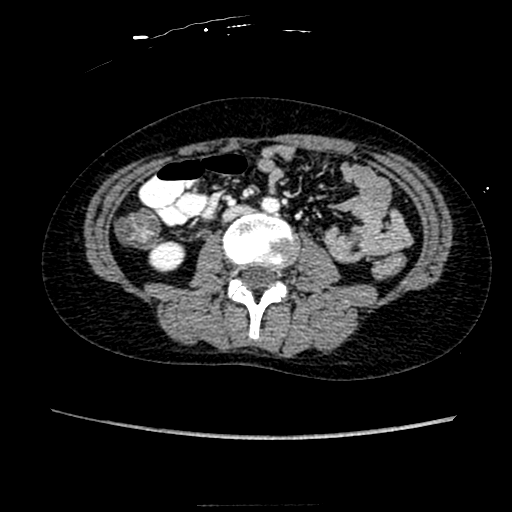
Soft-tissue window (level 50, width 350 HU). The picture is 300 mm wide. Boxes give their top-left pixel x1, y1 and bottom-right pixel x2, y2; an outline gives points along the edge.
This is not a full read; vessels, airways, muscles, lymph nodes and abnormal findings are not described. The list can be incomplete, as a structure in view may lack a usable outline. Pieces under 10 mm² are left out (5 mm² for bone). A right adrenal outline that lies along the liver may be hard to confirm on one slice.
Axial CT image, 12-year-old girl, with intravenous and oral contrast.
On this slice:
The small intestine is at outline [231, 151, 239, 152, 248, 159, 249, 166, 246, 172, 239, 176, 225, 176, 206, 171, 195, 187, 201, 193, 222, 193, 210, 219, 194, 216, 184, 223, 170, 226, 140, 200, 139, 188, 165, 164]; outline [274, 143, 289, 144, 295, 148, 295, 151, 293, 157, 289, 161, 277, 154, 273, 156, 272, 160, 283, 171, 284, 174, 275, 183, 275, 190, 270, 191, 268, 186, 269, 175, 266, 172, 264, 173, 260, 171, 258, 169, 257, 163, 258, 156, 262, 147]; outline [344, 161, 351, 165, 356, 163, 369, 167, 390, 181, 390, 207, 401, 212, 413, 238, 412, 245, 386, 255, 367, 255, 346, 264, 331, 256, 324, 242, 325, 231, 336, 225, 349, 237, 356, 222, 350, 212, 335, 208, 339, 202, 360, 192, 352, 181, 347, 182, 343, 178, 340, 165]. Large intestine at x1=114 y1=207 x2=160 y2=247; x1=371 y1=252 x2=406 y2=280. Right kidney: x1=150 y1=242 x2=183 y2=271. Bones: x1=223 y1=213 x2=290 y2=263; outline [234, 280, 239, 281, 250, 292, 253, 300, 256, 303, 261, 300, 264, 293, 271, 287, 280, 284, 285, 288, 284, 295, 278, 301, 268, 304, 264, 309, 259, 321, 258, 334, 254, 338, 250, 335, 250, 314, 248, 308, 245, 304, 234, 300, 229, 293, 230, 283]. Skin surface at outline [236, 96, 311, 102, 378, 122, 412, 140, 457, 180, 473, 201, 485, 227, 491, 252, 491, 281, 477, 322, 456, 347, 434, 361, 396, 375, 361, 381, 325, 381, 244, 364, 171, 365, 134, 359, 83, 339, 58, 316, 42, 280, 42, 245, 54, 209, 68, 187, 95, 158, 135, 130, 183, 108].